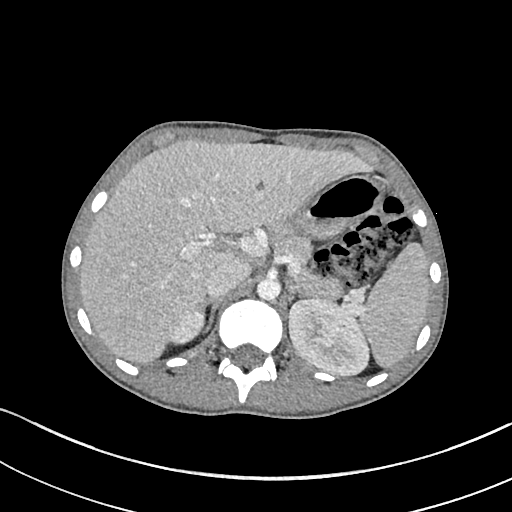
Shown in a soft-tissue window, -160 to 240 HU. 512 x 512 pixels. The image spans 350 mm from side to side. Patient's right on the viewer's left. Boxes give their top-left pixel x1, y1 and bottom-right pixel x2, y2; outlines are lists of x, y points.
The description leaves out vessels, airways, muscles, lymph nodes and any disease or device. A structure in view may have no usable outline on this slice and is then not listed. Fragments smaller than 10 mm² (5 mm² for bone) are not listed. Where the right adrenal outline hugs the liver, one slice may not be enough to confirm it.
Pediatric CT, axial slice, male, 16 years old, with contrast.
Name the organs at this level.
Liver, right kidney, right adrenal gland, spinal canal, duodenum, pancreas, left kidney, stomach, large intestine and spleen.
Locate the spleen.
Outline [413, 242, 421, 246, 427, 267, 425, 315, 405, 355, 396, 364, 382, 367, 376, 361, 360, 325, 359, 312, 373, 288].
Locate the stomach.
Outline [358, 173, 372, 176, 383, 183, 385, 190, 380, 202, 345, 230, 329, 239, 316, 240, 300, 233, 294, 222, 297, 214, 322, 190, 345, 176].
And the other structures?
- Liver: outline [185, 139, 346, 151, 360, 157, 373, 169, 352, 171, 334, 179, 279, 223, 236, 232, 216, 232, 213, 246, 247, 263, 251, 269, 249, 276, 222, 295, 206, 293, 170, 324, 165, 345, 156, 358, 147, 363, 134, 363, 116, 355, 105, 345, 87, 314, 80, 288, 84, 244, 96, 216, 127, 173, 148, 154]
- Right kidney: outline [189, 310, 193, 310, 204, 316, 204, 324, 199, 333, 192, 339, 183, 344, 176, 345, 172, 343, 168, 337, 170, 329, 172, 325, 185, 312]
- Right adrenal gland: outline [207, 297, 219, 298, 221, 302, 215, 310, 209, 331, 205, 335, 203, 335, 202, 331, 208, 322, 212, 304, 210, 303, 207, 305, 205, 313, 203, 314, 197, 311, 196, 309]
- Spinal canal: outline [247, 342, 255, 345, 261, 351, 263, 356, 262, 361, 258, 365, 251, 368, 244, 368, 238, 366, 231, 359, 232, 350, 236, 346]
- Duodenum: outline [291, 218, 293, 227, 299, 235, 291, 234, 278, 240, 273, 244, 271, 243, 267, 232, 267, 228, 271, 226, 277, 226]
- Pancreas: outline [291, 236, 298, 236, 311, 241, 313, 251, 307, 263, 309, 272, 317, 276, 330, 277, 340, 283, 344, 288, 344, 293, 340, 298, 299, 296, 295, 283, 302, 266, 300, 260, 292, 254, 274, 255, 273, 253, 273, 247, 276, 244]
- Left kidney: outline [310, 298, 331, 300, 355, 319, 365, 338, 369, 354, 367, 365, 358, 374, 344, 376, 325, 371, 295, 352, 288, 329, 289, 311, 296, 301]
- Large intestine: outline [388, 195, 400, 198, 413, 223, 415, 234, 371, 282, 346, 290, 335, 278, 310, 271, 310, 258, 318, 246, 343, 233, 374, 210]
- Bones: x1=70 y1=247 x2=81 y2=266; x1=77 y1=308 x2=91 y2=333; x1=92 y1=192 x2=106 y2=212; x1=116 y1=359 x2=137 y2=375; x1=167 y1=357 x2=186 y2=366; outline [268, 357, 271, 357, 272, 359, 276, 377, 274, 379, 270, 378, 268, 380, 257, 381, 249, 389, 245, 400, 241, 402, 238, 397, 238, 388, 234, 380, 218, 372, 221, 362, 225, 358, 227, 358, 231, 364, 238, 367, 244, 374, 248, 374, 256, 367, 258, 368, 262, 366]; outline [244, 300, 263, 302, 279, 316, 281, 337, 269, 352, 265, 352, 250, 342, 241, 343, 233, 348, 229, 348, 220, 336, 219, 329, 222, 314, 231, 305]; x1=315 y1=372 x2=333 y2=381; x1=367 y1=373 x2=387 y2=386; x1=413 y1=210 x2=426 y2=226; x1=416 y1=326 x2=429 y2=349; x1=429 y1=263 x2=440 y2=282
- Skin surface: outline [182, 120, 230, 122, 270, 129, 319, 128, 356, 132, 382, 144, 402, 164, 435, 218, 448, 280, 445, 320, 437, 344, 427, 360, 402, 385, 370, 403, 321, 417, 285, 419, 251, 413, 201, 415, 169, 409, 139, 397, 112, 381, 89, 359, 74, 337, 64, 312, 62, 261, 68, 235, 84, 200, 115, 158, 145, 130, 157, 124]